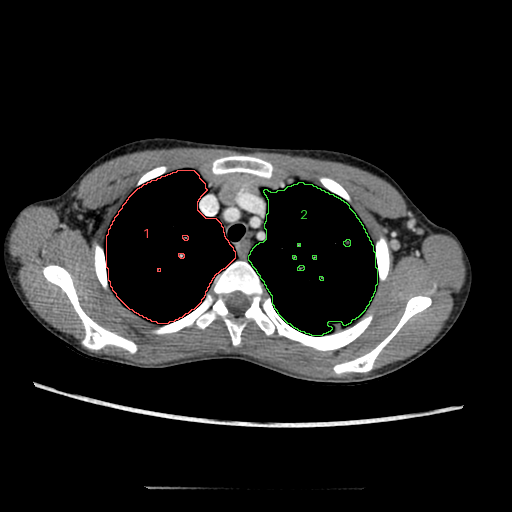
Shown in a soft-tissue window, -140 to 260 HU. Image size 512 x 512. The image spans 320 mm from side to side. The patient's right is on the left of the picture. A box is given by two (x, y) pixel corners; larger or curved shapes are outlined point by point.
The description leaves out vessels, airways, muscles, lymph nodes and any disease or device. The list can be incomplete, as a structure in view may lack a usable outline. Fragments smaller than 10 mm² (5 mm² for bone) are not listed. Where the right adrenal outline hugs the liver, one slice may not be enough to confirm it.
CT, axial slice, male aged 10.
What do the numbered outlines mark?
1: right lung
2: left lung
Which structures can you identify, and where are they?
Right lung: outline (177, 170) (194, 170) (205, 183) (207, 190) (198, 200) (197, 209) (206, 218) (216, 218) (221, 223) (224, 235) (235, 251) (235, 258) (214, 276) (194, 309) (174, 321) (157, 323) (129, 309) (112, 290) (106, 267) (106, 235) (114, 217) (137, 188). Spinal canal at (227, 291)-(248, 314). Esophagus: (237, 240)-(250, 259). The left lung is at outline (298, 182) (312, 184) (346, 202) (363, 225) (375, 252) (377, 284) (369, 304) (346, 325) (340, 321) (329, 321) (327, 324) (332, 329) (322, 335) (300, 331) (278, 314) (272, 304) (272, 296) (248, 260) (252, 248) (266, 238) (264, 223) (268, 200) (263, 190) (275, 192). The skeleton is at outline (51, 265) (63, 268) (70, 275) (78, 298) (77, 300) (84, 313) (100, 327) (132, 342) (136, 347) (134, 352) (114, 344) (105, 344) (98, 349) (94, 349) (83, 343) (86, 336) (86, 329) (73, 304) (67, 294) (58, 285) (49, 281) (43, 274) (43, 270); (95, 246)-(106, 286); (138, 166)-(165, 184); outline (208, 296) (211, 298) (211, 301) (207, 308) (201, 314) (202, 315) (211, 313) (213, 311) (214, 304) (219, 299) (223, 302) (227, 310) (227, 313) (225, 315) (216, 313) (214, 315) (214, 318) (203, 328) (200, 327) (194, 320) (191, 324) (184, 326) (174, 332) (157, 332) (159, 329) (176, 322) (193, 312) (207, 299); (212, 156)-(272, 177); (214, 262)-(261, 294); (225, 320)-(243, 345); outline (257, 296) (259, 297) (259, 308) (263, 314) (267, 314) (263, 305) (265, 301) (269, 299) (276, 314) (286, 324) (298, 332) (311, 337) (333, 335) (353, 327) (370, 316) (371, 319) (366, 328) (349, 343) (331, 350) (319, 350) (305, 345) (300, 341) (281, 335) (275, 326) (273, 331) (270, 334) (267, 334) (253, 318) (246, 317) (246, 311); outline (323, 178) (330, 179) (339, 184) (345, 190) (349, 198) (347, 199) (327, 188) (321, 181) (321, 179); outline (420, 295) (428, 297) (431, 300) (431, 303) (425, 309) (414, 314) (407, 320) (381, 349) (369, 370) (343, 371) (340, 373) (337, 373) (334, 370) (335, 366) (353, 361) (369, 353) (378, 346) (395, 329) (405, 311) (408, 301) (411, 298); (376, 239)-(389, 279). The outer skin contour is at outline (151, 138) (256, 148) (329, 150) (376, 166) (427, 218) (449, 231) (462, 246) (471, 272) (463, 308) (444, 335) (417, 358) (381, 379) (354, 385) (303, 381) (237, 359) (202, 360) (145, 370) (81, 355) (45, 328) (23, 304) (1, 262) (1, 242) (15, 218) (26, 207) (65, 191) (111, 150).